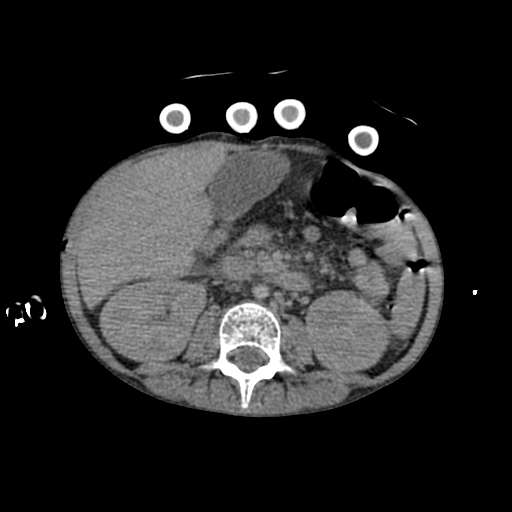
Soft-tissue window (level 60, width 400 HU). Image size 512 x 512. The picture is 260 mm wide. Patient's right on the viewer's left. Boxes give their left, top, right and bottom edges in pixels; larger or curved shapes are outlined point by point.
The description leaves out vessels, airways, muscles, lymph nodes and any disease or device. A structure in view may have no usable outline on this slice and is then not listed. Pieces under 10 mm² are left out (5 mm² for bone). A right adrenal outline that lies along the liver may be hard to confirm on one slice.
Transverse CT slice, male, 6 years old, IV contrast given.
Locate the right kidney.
Outline (158, 281) (200, 284) (205, 302) (196, 314) (189, 338) (180, 352) (162, 362) (140, 362) (120, 353) (107, 341) (102, 332) (100, 315) (108, 300) (120, 290).
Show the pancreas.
At left=240, top=224, right=271, bottom=247; left=258, top=260, right=282, bottom=271.
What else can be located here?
- Liver: outline (198, 148) (220, 148) (223, 153) (203, 190) (209, 206) (209, 219) (199, 229) (188, 268) (172, 276) (125, 279) (90, 306) (84, 299) (80, 284) (78, 247) (82, 225) (95, 201) (116, 179) (138, 164)
- Gallbladder: outline (248, 150) (272, 150) (284, 154) (289, 160) (289, 170) (272, 191) (256, 200) (240, 216) (228, 221) (216, 211) (210, 197) (209, 185) (225, 158)
- Duodenum: outline (225, 255) (238, 256) (248, 266) (261, 272) (275, 273) (280, 270) (288, 269) (301, 271) (308, 277) (310, 287) (306, 290) (283, 289) (274, 281) (261, 275) (251, 276) (243, 281) (228, 281) (220, 273) (220, 261)
- Small intestine: left=302, top=225, right=320, bottom=243; outline (354, 248) (361, 249) (369, 261) (377, 262) (383, 270) (389, 290) (386, 298) (380, 304) (374, 305) (360, 291) (352, 278) (348, 253); outline (409, 231) (413, 232) (417, 243) (419, 252) (419, 255) (417, 257) (410, 257) (397, 266) (393, 267) (385, 263) (374, 252) (379, 245) (389, 240) (400, 237)
- Large intestine: outline (215, 218) (219, 218) (222, 221) (231, 225) (214, 250) (210, 253) (204, 253) (199, 249) (200, 237) (206, 226); outline (329, 154) (388, 187) (411, 209) (411, 227) (390, 239) (368, 240) (315, 209) (308, 201) (309, 184); left=390, top=258, right=429, bottom=341
- Left kidney: outline (342, 290) (361, 295) (388, 327) (383, 352) (367, 367) (352, 370) (326, 367) (316, 356) (308, 337) (306, 317) (311, 304) (326, 294)
- Skeleton: outline (246, 303) (256, 304) (273, 315) (279, 327) (280, 361) (291, 370) (278, 370) (270, 378) (258, 380) (252, 388) (246, 407) (243, 407) (240, 385) (235, 378) (226, 375) (219, 368) (205, 370) (200, 366) (212, 361) (220, 354) (220, 328) (225, 315) (232, 308) with a hole (239, 345) (255, 345) (264, 351) (270, 360) (252, 372) (243, 372) (226, 359) (227, 353)
- Outer skin contour: outline (214, 130) (250, 140) (283, 137) (325, 142) (360, 168) (395, 184) (424, 214) (435, 234) (441, 255) (443, 301) (429, 345) (405, 374) (360, 399) (336, 408) (300, 415) (246, 417) (192, 409) (156, 399) (119, 379) (87, 350) (66, 313) (59, 274) (62, 239) (76, 204) (102, 173) (127, 156) (156, 143) (179, 142)